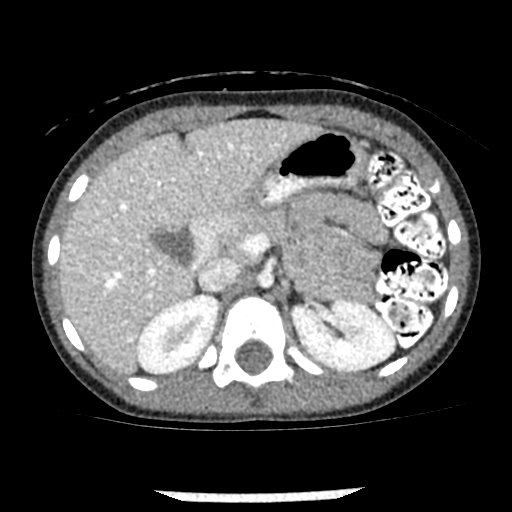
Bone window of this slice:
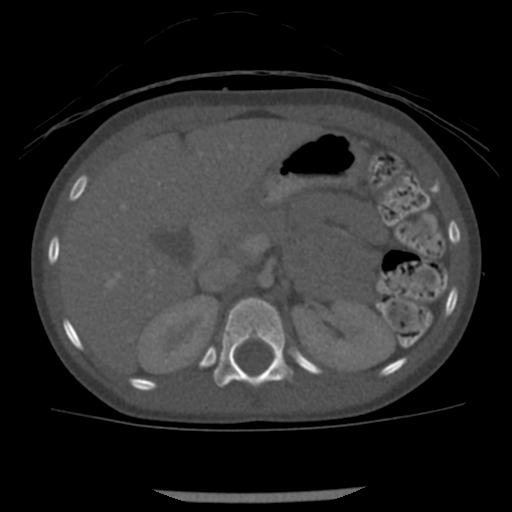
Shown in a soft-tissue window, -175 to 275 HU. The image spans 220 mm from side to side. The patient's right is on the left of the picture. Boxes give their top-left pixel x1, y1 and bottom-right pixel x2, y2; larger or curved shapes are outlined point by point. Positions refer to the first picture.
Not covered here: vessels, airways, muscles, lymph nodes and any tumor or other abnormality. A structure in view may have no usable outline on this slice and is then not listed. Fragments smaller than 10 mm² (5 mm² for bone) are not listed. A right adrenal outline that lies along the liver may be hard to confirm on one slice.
Axial CT, 3-year-old female, IV and oral contrast given.
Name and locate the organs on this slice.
Liver: outline [244, 118, 289, 120, 322, 128, 288, 147, 240, 199, 199, 213, 182, 230, 160, 230, 149, 234, 149, 243, 183, 270, 193, 281, 194, 290, 186, 297, 161, 306, 149, 317, 134, 343, 137, 371, 130, 375, 117, 373, 86, 344, 62, 301, 59, 260, 62, 238, 70, 217, 93, 181, 134, 146, 162, 134, 173, 133, 182, 138, 198, 128]
Gallbladder: x1=150 y1=232 x2=193 y2=263
Stomach: outline [329, 130, 346, 133, 360, 143, 365, 159, 362, 179, 350, 187, 306, 189, 285, 203, 263, 211, 253, 211, 247, 198, 266, 172, 291, 148, 311, 136]
Pancreas: outline [279, 209, 283, 209, 285, 212, 286, 239, 273, 244, 269, 235, 265, 231, 256, 231, 244, 237, 239, 242, 239, 247, 243, 254, 251, 258, 257, 258, 261, 254, 260, 260, 253, 265, 243, 265, 227, 254, 224, 249, 224, 238, 228, 233, 264, 214]
Duodenum: outline [238, 202, 245, 204, 255, 216, 228, 231, 222, 239, 224, 255, 207, 262, 195, 277, 191, 276, 187, 271, 188, 265, 195, 254, 194, 241, 188, 231, 191, 222, 199, 216, 221, 210]
Small intestine: outline [362, 185, 365, 185, 381, 222, 389, 231, 375, 270, 371, 305, 348, 298, 321, 301, 299, 294, 290, 283, 280, 257, 280, 246, 289, 238, 288, 204, 306, 192, 353, 189]
Large intestine: outline [376, 149, 398, 154, 407, 167, 417, 173, 432, 200, 429, 210, 437, 217, 447, 243, 447, 250, 440, 258, 449, 272, 447, 288, 429, 306, 434, 315, 432, 325, 408, 349, 400, 346, 395, 332, 374, 304, 380, 260, 393, 231, 383, 222, 366, 182, 368, 161]
Right kidney: outline [200, 294, 208, 294, 220, 303, 213, 332, 203, 351, 192, 363, 181, 369, 164, 374, 145, 371, 138, 362, 136, 349, 142, 329, 166, 306]
Left kidney: outline [338, 300, 361, 304, 385, 322, 396, 339, 395, 350, 389, 358, 364, 370, 341, 373, 325, 366, 305, 349, 295, 330, 291, 307, 295, 304, 308, 306, 319, 315, 334, 335, 344, 338, 346, 329, 330, 308]
Skeleton: x1=47 y1=236 x2=60 y2=264; x1=63 y1=318 x2=83 y2=350; x1=68 y1=174 x2=88 y2=201; x1=129 y1=377 x2=156 y2=391; x1=199 y1=345 x2=217 y2=368; outline [247, 297, 260, 298, 277, 311, 286, 335, 283, 358, 293, 371, 291, 381, 284, 378, 254, 386, 244, 381, 232, 380, 222, 387, 214, 381, 213, 371, 219, 361, 222, 349, 221, 333, 227, 315, 237, 302] with a hole [251, 337, 266, 343, 274, 356, 267, 368, 254, 376, 247, 374, 234, 359, 235, 350]; x1=288 y1=346 x2=322 y2=374; x1=379 y1=357 x2=407 y2=375; x1=444 y1=286 x2=457 y2=316; x1=448 y1=220 x2=460 y2=244
Outer skin contour: outline [291, 87, 341, 88, 390, 104, 411, 117, 450, 162, 471, 205, 480, 246, 477, 292, 459, 340, 439, 367, 406, 394, 379, 409, 347, 418, 300, 422, 180, 423, 133, 417, 112, 408, 85, 387, 64, 364, 49, 339, 36, 303, 32, 246, 38, 217, 52, 184, 73, 154, 104, 121, 136, 102, 181, 90]